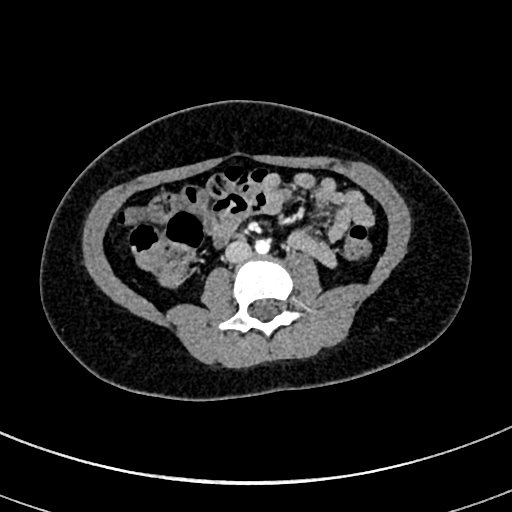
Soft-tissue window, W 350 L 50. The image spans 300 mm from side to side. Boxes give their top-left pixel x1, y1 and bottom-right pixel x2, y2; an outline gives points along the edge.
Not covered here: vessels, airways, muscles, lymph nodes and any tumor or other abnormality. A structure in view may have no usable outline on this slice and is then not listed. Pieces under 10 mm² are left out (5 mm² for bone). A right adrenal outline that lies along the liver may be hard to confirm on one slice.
Axial CT, female aged 6, contrast given.
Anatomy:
| Organ or tissue | Where |
|---|---|
| Small intestine | outline [261, 166, 267, 168, 271, 173, 279, 175, 281, 179, 279, 187, 291, 189, 291, 198, 282, 204, 281, 210, 276, 215, 260, 213, 246, 217, 235, 228, 225, 246, 215, 249, 211, 237, 206, 233, 206, 217, 210, 204, 215, 200, 225, 198, 245, 171]; outline [297, 172, 313, 175, 318, 186, 323, 178, 331, 177, 336, 183, 335, 189, 338, 192, 359, 190, 375, 218, 372, 226, 359, 222, 350, 223, 343, 237, 329, 246, 337, 262, 332, 269, 287, 243, 290, 232, 299, 226, 311, 225, 320, 232, 327, 233, 338, 209, 331, 202, 319, 207, 311, 192, 294, 182, 293, 177] |
| Large intestine | outline [231, 165, 241, 166, 244, 170, 228, 194, 209, 204, 204, 219, 204, 238, 196, 250, 192, 273, 176, 287, 162, 287, 150, 271, 137, 266, 127, 239, 133, 227, 118, 225, 117, 212, 125, 206, 145, 206, 161, 192, 179, 193, 186, 184, 203, 188, 210, 176]; outline [354, 223, 362, 224, 368, 228, 368, 238, 373, 247, 370, 255, 366, 259, 361, 261, 348, 261, 342, 256, 342, 245, 344, 238, 350, 225] |
| Bones | outline [260, 261, 277, 264, 283, 268, 288, 274, 292, 286, 285, 299, 263, 297, 251, 301, 246, 308, 248, 315, 262, 323, 271, 321, 285, 311, 298, 315, 287, 325, 281, 324, 269, 334, 255, 327, 251, 327, 246, 331, 220, 328, 219, 325, 233, 317, 240, 308, 234, 295, 234, 284, 240, 268, 249, 262] |
| Skin surface | outline [224, 100, 276, 102, 356, 126, 412, 158, 450, 195, 467, 225, 471, 269, 459, 310, 433, 342, 394, 365, 349, 381, 213, 401, 153, 397, 116, 387, 91, 373, 66, 349, 48, 322, 39, 288, 44, 242, 61, 199, 75, 179, 103, 151, 124, 136, 166, 114] |